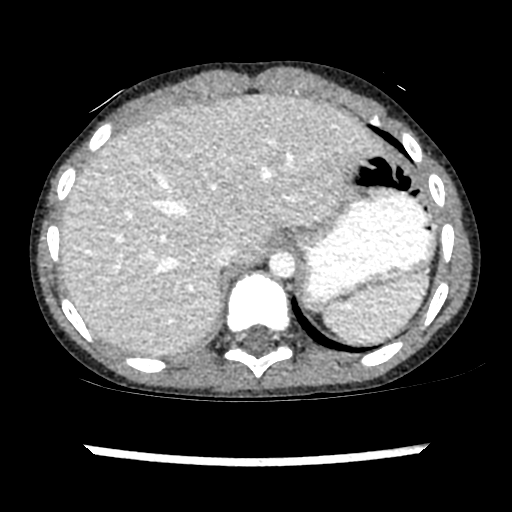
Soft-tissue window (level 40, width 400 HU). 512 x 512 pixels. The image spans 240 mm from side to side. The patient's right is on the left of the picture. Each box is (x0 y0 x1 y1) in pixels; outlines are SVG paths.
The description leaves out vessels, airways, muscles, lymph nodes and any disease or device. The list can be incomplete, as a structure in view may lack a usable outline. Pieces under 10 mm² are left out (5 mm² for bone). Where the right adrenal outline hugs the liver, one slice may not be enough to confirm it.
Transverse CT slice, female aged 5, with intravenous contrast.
Structures:
- Liver: outline M258 93L285 94L337 108L359 122L385 148H362L347 157L343 168L344 198L329 218L315 225L281 229L272 235L266 250L256 260L233 263L221 271L217 280V320L210 334L197 346L180 354L156 357L131 353L108 344L79 313L62 270L63 211L80 172L112 138L153 114L190 102Z
- Vertebral canal: (242 324 274 356)
- Esophagus: (273 230 296 248)
- Stomach: outline M368 149L381 150L401 160L421 185L436 229L433 260L421 271L361 287L329 301L315 312L302 303L305 265L296 247L298 232L321 226L340 211L346 200V163L356 152Z
- Left lung: outline M298 312L303 319L328 342L327 343L320 342L309 333L308 328L301 323L298 316Z
- Spleen: outline M426 270L430 272L429 284L421 305L397 333L384 341L370 345L348 343L332 333L322 321L323 308L334 300L380 282Z
- Bone: (47 226 59 260); (57 168 75 199); outline M66 299L73 305L83 320L85 327L91 337L90 341L87 340L74 327L63 312L62 302Z; (89 124 110 150); (126 357 164 372); outline M280 347L288 348L292 353L291 355L286 359L274 362L269 365L258 377L244 363L237 360L228 359L225 356V354L230 350L239 349L253 356L256 359H259L273 351H276Z; outline M253 274H260L269 278L283 290L288 320L282 329H273L262 323H255L240 330H232L229 326V301L232 290L240 280Z; outline M396 342H400L402 344L401 347L386 361L372 366H367L362 362L364 356L384 346Z; (402 133 421 161); outline M442 283H444L448 288L447 295L433 319L426 325L424 322L429 304L435 291Z; (428 174 444 206); (441 224 454 261)
- Body surface (skin): outline M279 60L322 64L369 82L394 100L443 153L463 187L479 239L478 282L465 317L450 338L419 366L394 381L360 391L293 399H191L136 391L100 377L79 362L54 335L40 309L32 282V221L52 167L106 102L129 86L193 65Z